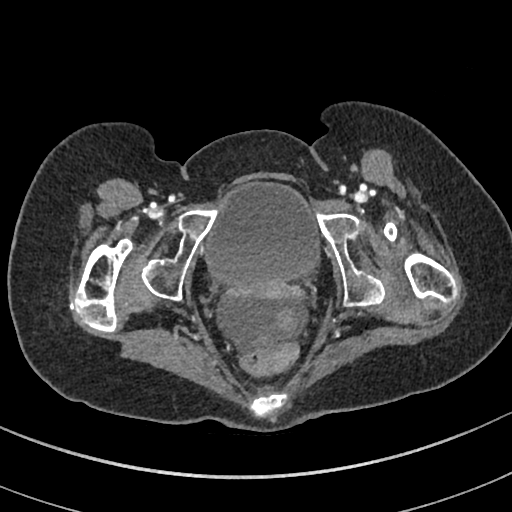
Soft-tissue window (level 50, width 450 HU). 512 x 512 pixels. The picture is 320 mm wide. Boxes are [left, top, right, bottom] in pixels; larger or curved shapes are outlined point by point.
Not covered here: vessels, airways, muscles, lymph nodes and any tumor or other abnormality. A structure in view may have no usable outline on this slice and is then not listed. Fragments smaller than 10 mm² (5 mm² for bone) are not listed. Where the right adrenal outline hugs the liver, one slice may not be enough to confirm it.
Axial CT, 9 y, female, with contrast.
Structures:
Upper right femur at outline 123,238 131,240 132,246 121,264 113,290 116,327 111,332 100,331 91,327 80,317 75,309 74,299 82,281 86,263 93,250 101,244 115,246. Bladder: outline 250,182 283,184 296,190 305,200 315,219 320,241 320,259 313,269 293,279 243,287 223,284 212,275 205,256 208,235 227,193 235,186. Rectum: [239, 342, 299, 376]. Large bowel: [252, 335, 273, 348]; [277, 307, 297, 330]. The uterus with cervix is at [252, 283, 288, 298]. Upper left femur at [383, 222, 397, 241]; [404, 252, 457, 303]. Remaining bones: outline 191,210 215,210 217,213 211,227 196,247 185,270 181,280 181,298 169,300 153,293 147,287 142,279 142,270 151,260 169,260 175,256 181,245 184,233 179,227 180,217; outline 273,394 285,395 285,397 281,400 280,405 273,407 262,414 258,414 252,408 254,400 258,398 268,398; outline 318,214 347,214 354,216 358,220 352,238 345,242 347,254 356,269 379,280 384,285 385,292 380,302 358,305 344,301 342,298 344,279 334,249 322,233 318,223. Body surface (skin): outline 344,101 380,104 419,121 460,160 510,222 511,329 477,365 432,391 378,407 333,413 274,434 233,429 210,421 168,425 104,413 61,396 31,367 18,342 10,313 8,259 14,227 26,192 43,160 64,138 89,124 128,122 147,131 164,158 180,161 215,140 250,130 276,130 302,140 313,140 323,130 327,109.